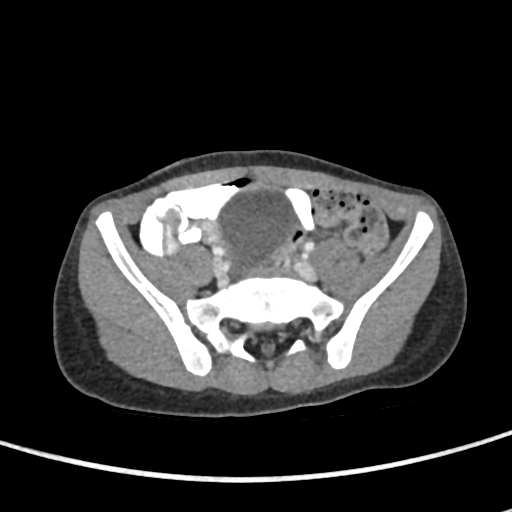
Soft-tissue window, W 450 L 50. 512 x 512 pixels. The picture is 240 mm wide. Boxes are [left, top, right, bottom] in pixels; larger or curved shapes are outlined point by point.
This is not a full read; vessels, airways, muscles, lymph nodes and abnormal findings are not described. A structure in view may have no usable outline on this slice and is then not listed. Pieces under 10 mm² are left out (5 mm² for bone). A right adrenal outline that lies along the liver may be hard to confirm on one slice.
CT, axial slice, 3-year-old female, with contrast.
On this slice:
| Label | Position |
|---|---|
| Small intestine | outline 242,176 251,176 255,182 239,190 219,210 216,218 222,235 219,242 187,243 170,257 155,256 143,248 140,242 140,225 152,202 168,192 192,189; outline 288,187 302,190 309,196 310,213 314,226 312,230 307,230 298,219 289,198 284,192 284,190 |
| Urinary bladder | outline 251,187 273,188 284,194 294,217 293,228 287,240 266,260 233,282 228,276 233,265 232,257 218,217 221,209 235,195 |
| Large intestine | outline 298,225 304,229 306,234 298,244 294,252 288,258 272,260 271,257 275,252 282,248 288,242 295,228; outline 325,186 353,188 371,197 385,217 388,229 387,243 377,251 364,255 356,252 349,245 342,225 330,229 318,227 312,216 311,194 315,188 |
| Skeleton | outline 107,211 111,214 116,231 137,268 155,288 175,303 194,337 206,348 211,361 211,367 206,374 198,375 186,368 164,321 114,261 96,225 98,217; outline 257,277 290,278 301,282 339,302 343,306 342,312 319,331 307,316 279,323 252,323 225,316 218,322 219,330 231,342 244,337 242,347 253,361 236,356 229,350 219,351 207,334 190,320 187,301 208,298 224,288; [289, 340, 304, 353]; outline 421,211 431,220 433,225 431,231 409,263 367,309 355,335 348,363 342,368 332,367 328,361 326,348 328,342 340,331 354,304 391,269 410,236 418,212 |
| Outer skin contour | outline 261,149 314,156 388,182 417,188 436,202 453,235 466,284 463,328 446,361 430,376 409,386 371,390 323,405 245,417 189,420 137,415 117,410 77,389 65,377 56,358 52,313 60,266 83,211 98,197 177,160 211,152 |